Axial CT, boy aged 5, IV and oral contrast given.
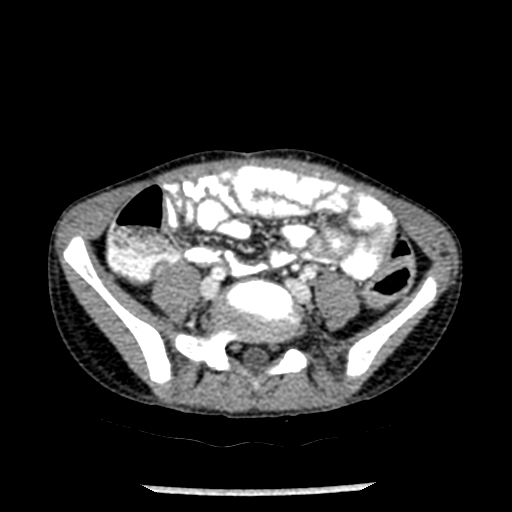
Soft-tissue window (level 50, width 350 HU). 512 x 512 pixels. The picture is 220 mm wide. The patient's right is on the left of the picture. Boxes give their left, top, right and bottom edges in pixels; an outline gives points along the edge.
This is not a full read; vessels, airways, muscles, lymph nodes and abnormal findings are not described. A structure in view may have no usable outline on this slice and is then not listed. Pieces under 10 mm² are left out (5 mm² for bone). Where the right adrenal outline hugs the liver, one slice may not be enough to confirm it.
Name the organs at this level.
Large bowel and small bowel.
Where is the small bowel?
Outline (243, 164) (276, 166) (332, 178) (353, 185) (387, 204) (395, 214) (397, 225) (379, 270) (358, 281) (338, 265) (308, 259) (239, 276) (231, 276) (230, 266) (225, 262) (211, 266) (189, 263) (184, 251) (197, 244) (226, 247) (239, 260) (256, 262) (268, 245) (284, 244) (279, 232) (283, 225) (301, 223) (317, 227) (328, 219) (328, 214) (277, 220) (253, 217) (253, 233) (243, 240) (199, 234) (190, 229) (186, 229) (182, 236) (174, 236) (166, 218) (165, 185).
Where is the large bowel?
Outline (162, 182) (163, 226) (180, 254) (174, 263) (159, 267) (148, 283) (133, 284) (110, 270) (107, 258) (108, 232) (115, 214) (132, 195) (150, 183); outline (400, 229) (407, 237) (414, 254) (415, 276) (413, 282) (405, 294) (394, 303) (380, 309) (367, 309) (362, 289) (369, 280) (383, 270) (396, 234).
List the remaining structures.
Bone: outline (75, 237) (82, 239) (95, 274) (111, 296) (124, 309) (151, 326) (159, 334) (170, 365) (170, 377) (166, 381) (160, 383) (150, 377) (143, 352) (130, 329) (101, 295) (64, 258) (65, 250); outline (226, 331) (235, 335) (235, 337) (228, 340) (224, 346) (224, 351) (228, 363) (228, 367) (226, 369) (217, 369) (214, 366) (208, 365) (202, 359) (197, 361) (194, 360) (182, 353) (176, 347) (175, 340) (181, 334) (191, 336) (197, 340) (207, 341) (218, 333); left=228, top=281, right=295, bottom=321; left=270, top=349, right=306, bottom=373; outline (430, 277) (435, 283) (435, 294) (433, 298) (388, 336) (362, 373) (353, 376) (349, 375) (347, 370) (351, 348) (361, 339) (387, 324) (400, 314) (411, 303) (426, 280)
Body surface (skin): outline (278, 148) (308, 150) (343, 162) (422, 204) (451, 228) (462, 255) (461, 290) (451, 321) (429, 356) (408, 377) (375, 397) (330, 411) (289, 417) (240, 419) (185, 413) (133, 401) (100, 385) (69, 353) (59, 335) (50, 306) (48, 247) (62, 213) (91, 192) (181, 156) (209, 150)